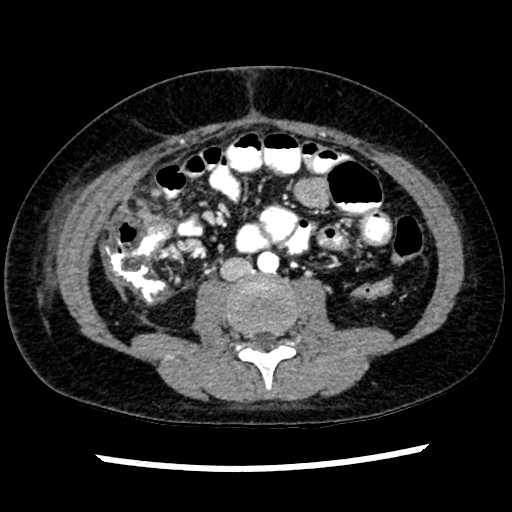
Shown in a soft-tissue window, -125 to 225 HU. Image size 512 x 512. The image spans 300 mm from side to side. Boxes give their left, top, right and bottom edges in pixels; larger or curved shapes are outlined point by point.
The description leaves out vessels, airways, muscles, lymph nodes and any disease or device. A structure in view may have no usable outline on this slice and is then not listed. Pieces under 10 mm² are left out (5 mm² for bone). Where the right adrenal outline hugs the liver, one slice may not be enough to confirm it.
Axial CT image, boy, 10 years old, contrast-enhanced.
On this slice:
Small intestine at outline (249, 130) (262, 133) (286, 131) (300, 140) (319, 142) (360, 161) (382, 185) (384, 201) (381, 207) (392, 221) (391, 239) (378, 246) (364, 242) (358, 228) (363, 217) (338, 209) (331, 199) (321, 209) (301, 204) (292, 189) (298, 181) (313, 175) (302, 161) (298, 171) (287, 176) (278, 176) (264, 165) (251, 174) (232, 169) (231, 172) (241, 181) (237, 204) (210, 187) (210, 170) (197, 178) (189, 177) (178, 199) (185, 214) (196, 212) (205, 223) (203, 233) (194, 237) (173, 235) (165, 241) (155, 259) (134, 260) (130, 253) (142, 240) (145, 227) (136, 213) (135, 202) (139, 197) (152, 200) (148, 190) (150, 175) (169, 162) (180, 163) (208, 145) (225, 144); left=234, top=203, right=297, bottom=253; left=316, top=223, right=349, bottom=253. Large intestine: outline (119, 213) (132, 215) (142, 223) (141, 238) (131, 249) (129, 255) (135, 262) (149, 262) (157, 275) (175, 290) (175, 294) (169, 299) (154, 305) (146, 304) (123, 286) (108, 269) (104, 256) (104, 229) (108, 220); outline (301, 216) (315, 220) (318, 223) (319, 227) (309, 241) (308, 250) (305, 254) (296, 257) (284, 256) (282, 255) (278, 247) (295, 230) (299, 218); outline (390, 274) (393, 275) (393, 290) (389, 295) (373, 300) (364, 301) (355, 299) (348, 294) (350, 291) (363, 282) (377, 282); left=390, top=213, right=424, bottom=266. The skeleton is at outline (281, 345) (293, 348) (295, 350) (295, 353) (289, 358) (281, 359) (276, 364) (271, 375) (271, 386) (267, 388) (260, 369) (252, 361) (245, 361) (241, 359) (238, 354) (243, 349) (246, 348) (250, 348) (252, 350) (267, 354). Outer skin contour at outline (251, 65) (312, 68) (359, 82) (412, 112) (452, 151) (485, 203) (503, 259) (505, 299) (499, 329) (490, 350) (472, 373) (441, 395) (394, 413) (349, 423) (254, 427) (171, 425) (108, 413) (55, 392) (40, 380) (22, 356) (1, 294) (1, 264) (14, 220) (26, 194) (49, 161) (83, 127) (127, 96) (180, 74).